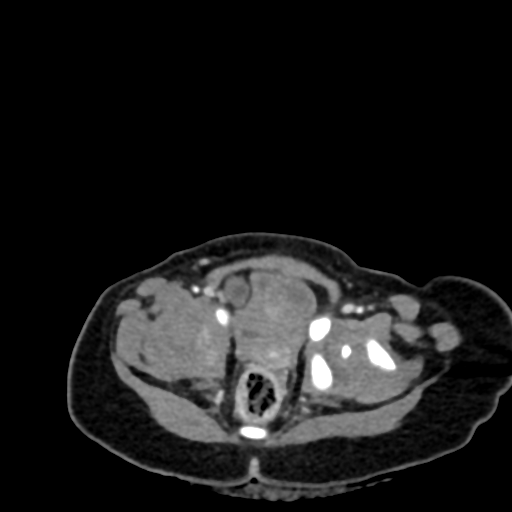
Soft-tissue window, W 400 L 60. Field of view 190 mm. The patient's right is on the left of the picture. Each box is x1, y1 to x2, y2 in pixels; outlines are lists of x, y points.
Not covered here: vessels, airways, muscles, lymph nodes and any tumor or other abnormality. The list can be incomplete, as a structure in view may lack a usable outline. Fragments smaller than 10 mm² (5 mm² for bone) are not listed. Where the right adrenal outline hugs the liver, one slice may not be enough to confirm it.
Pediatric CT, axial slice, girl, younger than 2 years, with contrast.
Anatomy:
Urinary bladder: outline [253, 271, 265, 271, 275, 276, 275, 279, 265, 288, 262, 297, 263, 311, 272, 322, 280, 322, 288, 312, 289, 279, 303, 283, 312, 292, 315, 307, 305, 323, 301, 341, 272, 338, 243, 342, 236, 338, 236, 327, 253, 292, 250, 282, 250, 273]; 4.6 cm²
Rectum: outline [254, 363, 266, 364, 272, 367, 280, 375, 283, 386, 282, 403, 278, 414, 271, 421, 262, 424, 252, 424, 243, 421, 234, 410, 234, 393, 238, 380, 245, 369]; 3.4 cm²
Uterus and cervix: x1=245 y1=341 x2=293 y2=371; 1.5 cm²
Gonad (ovary): x1=223 y1=275 x2=249 y2=306
Left femoral head: x1=340 y1=344 x2=351 y2=357; x1=367 y1=338 x2=395 y2=370
Other bones: x1=216 y1=309 x2=227 y2=324; x1=241 y1=427 x2=265 y2=438; x1=309 y1=317 x2=330 y2=341; x1=311 y1=354 x2=331 y2=389
Skin surface: outline [240, 232, 282, 232, 320, 240, 367, 266, 402, 276, 416, 285, 438, 276, 463, 276, 488, 286, 510, 299, 510, 389, 499, 399, 490, 418, 458, 449, 438, 459, 376, 473, 344, 489, 283, 489, 260, 481, 231, 485, 187, 483, 137, 467, 101, 447, 78, 428, 66, 399, 70, 356, 90, 310, 101, 295, 119, 280, 180, 250]